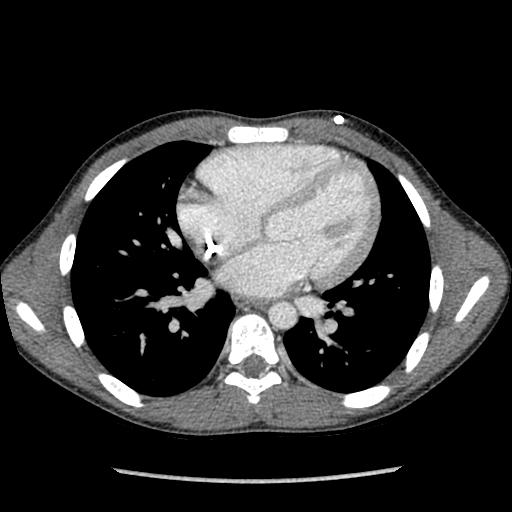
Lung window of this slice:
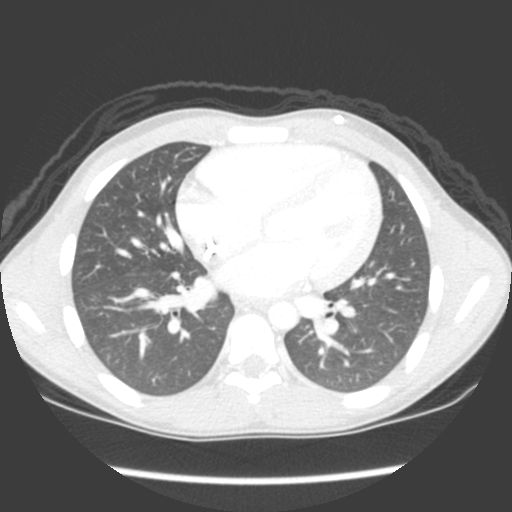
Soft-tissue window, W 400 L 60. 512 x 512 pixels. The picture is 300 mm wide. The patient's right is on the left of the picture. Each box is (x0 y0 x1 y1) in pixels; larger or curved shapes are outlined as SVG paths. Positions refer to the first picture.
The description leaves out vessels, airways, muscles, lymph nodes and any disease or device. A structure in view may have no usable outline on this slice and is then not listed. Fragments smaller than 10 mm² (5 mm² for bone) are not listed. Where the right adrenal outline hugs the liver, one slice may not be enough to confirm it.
Transverse CT slice, boy aged 12, IV and oral contrast given.
On this slice:
Spinal canal: (241 355 266 377)
Right lung: outline M172 142L203 144L209 150L181 181L175 197L177 224L173 226L168 214H164L166 241H161L159 246L167 252L171 248L182 252L187 247L206 272L197 276L190 285L180 283L174 293L156 296L145 287H136L128 295L112 299L116 304H122L139 298L143 301L139 306L141 309L168 314L167 330L178 334L180 341L190 336L181 325L182 309L197 318L198 311L222 292L229 297L233 315L213 364L198 381L176 393L151 395L117 377L90 346L74 303L72 267L80 228L98 193L128 163Z with a hole M133 237L143 244L140 248L132 244Z with a hole M118 247L125 249L130 257L117 253Z with a hole M173 271L180 274L178 281L169 275Z with a hole M142 328L150 343L141 358L137 335Z; 80.4 cm²
Left lung: outline M371 162L382 166L397 181L419 219L429 255L427 308L409 347L392 369L367 387L338 391L304 375L292 361L284 337L302 318H307L313 325L308 332L315 334L321 342L317 350L320 356L323 357L329 348L348 353L333 337L339 325L336 315L351 318L356 311L346 299L332 301L324 295L347 280L353 289L376 282L374 277H355L374 246L383 217L382 197L369 165Z; 50.3 cm²
Heart: outline M244 144L332 146L355 156L365 165L377 189L381 215L366 257L344 279L327 289L304 295L246 298L225 291L193 252L177 218L180 188L213 150Z; 88.9 cm²
Esophagus: (236 298 267 313); 1.3 cm²
Bones: outline M20 304H25L31 309L42 326L40 329H35L22 319L18 313V306Z; (60 236 75 272); (64 308 83 344); outline M120 161L123 162L122 165L92 197L87 198L86 193L93 180L105 169Z; outline M103 375L111 376L130 388L136 394L139 405L135 406L125 403L111 393L100 380L101 376Z; outline M232 373L240 374L245 378L255 379L262 378L270 373H274L279 377L280 381L262 390L258 394V400L254 403L249 400V393L246 390L226 382V378Z; (228 126 287 143); (229 314 277 363); (345 386 388 407); outline M401 177H403L412 185L421 198L429 217V222L427 224L424 223L420 218L401 183Z; outline M423 334L427 336V344L425 350L418 362L413 368L409 370L406 366L408 353L416 339Z; (430 268 443 309); outline M483 277L487 278L488 280L487 287L463 318L458 320L456 316L465 301L468 293L473 285Z
Skin surface: outline M188 109L218 110L251 117L303 110H336L364 119L394 137L510 257V298L485 340L450 375L402 410L364 425L323 433L194 436L155 431L99 409L39 372L23 357L14 339L1 299V260L39 222L77 169L101 145L144 120Z